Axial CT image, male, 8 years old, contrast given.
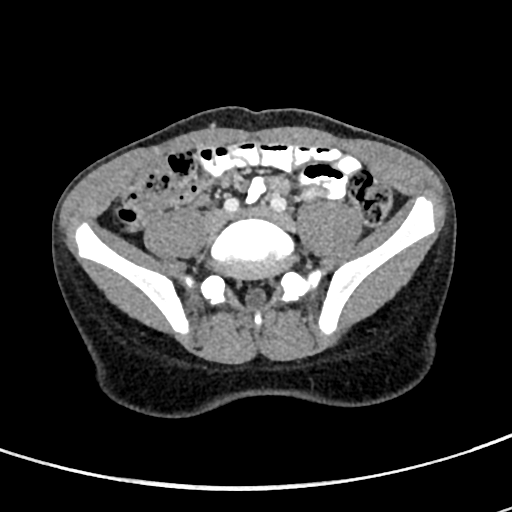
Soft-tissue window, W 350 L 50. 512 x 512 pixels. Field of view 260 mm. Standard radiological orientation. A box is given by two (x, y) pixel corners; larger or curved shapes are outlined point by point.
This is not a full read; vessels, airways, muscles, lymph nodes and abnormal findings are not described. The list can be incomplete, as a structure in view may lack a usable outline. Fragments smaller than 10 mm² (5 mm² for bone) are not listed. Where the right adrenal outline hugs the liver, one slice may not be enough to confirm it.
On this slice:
| Label | Position |
|---|---|
| Large intestine | outline (187, 147) (196, 149) (198, 164) (195, 175) (177, 197) (178, 203) (142, 229) (128, 233) (124, 231) (116, 216) (116, 203) (128, 182) (149, 161); outline (361, 169) (369, 170) (380, 178) (389, 187) (393, 195) (391, 207) (385, 220) (380, 225) (372, 228) (366, 226) (361, 215) (349, 202) (347, 197) (348, 181) (355, 172) |
| Small intestine | outline (240, 141) (335, 147) (353, 155) (361, 165) (349, 176) (345, 196) (341, 199) (308, 202) (299, 195) (285, 195) (270, 189) (255, 203) (247, 204) (245, 199) (252, 178) (281, 176) (284, 171) (274, 165) (246, 165) (232, 174) (228, 188) (208, 187) (209, 201) (205, 205) (181, 206) (179, 198) (199, 169) (199, 150) |
| Bones | outline (84, 223) (101, 242) (118, 255) (140, 267) (161, 274) (172, 283) (187, 321) (188, 329) (185, 333) (176, 331) (151, 299) (127, 278) (111, 268) (79, 254) (75, 235) (77, 229); outline (212, 275) (219, 276) (224, 282) (224, 300) (213, 304) (211, 302) (211, 299) (205, 297) (201, 290) (202, 283); outline (249, 219) (264, 220) (277, 226) (291, 239) (293, 243) (292, 250) (278, 259) (273, 253) (269, 253) (264, 259) (258, 261) (234, 258) (223, 261) (216, 259) (212, 255) (211, 250) (218, 236) (231, 224); outline (316, 271) (319, 271) (320, 276) (315, 286) (311, 285) (302, 295) (300, 295) (295, 300) (286, 301) (282, 299) (284, 289) (281, 284) (281, 280) (286, 273) (294, 272) (306, 281) (310, 275); outline (419, 197) (423, 197) (432, 204) (434, 230) (371, 271) (349, 295) (341, 309) (335, 329) (325, 333) (320, 328) (319, 319) (335, 272) (344, 264) (379, 247) (392, 236) (404, 222) |
| Skin surface | outline (224, 106) (299, 108) (330, 116) (413, 148) (431, 161) (446, 180) (456, 215) (453, 272) (431, 364) (423, 378) (404, 394) (363, 407) (338, 407) (289, 397) (254, 397) (233, 401) (198, 415) (171, 419) (132, 411) (113, 400) (102, 388) (56, 280) (51, 252) (52, 218) (56, 204) (74, 177) (98, 159) (182, 118) |